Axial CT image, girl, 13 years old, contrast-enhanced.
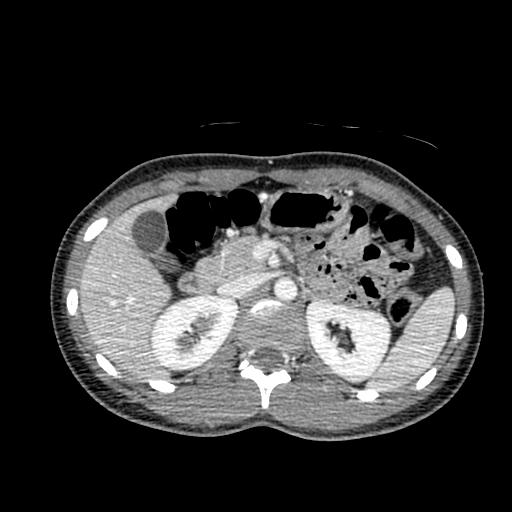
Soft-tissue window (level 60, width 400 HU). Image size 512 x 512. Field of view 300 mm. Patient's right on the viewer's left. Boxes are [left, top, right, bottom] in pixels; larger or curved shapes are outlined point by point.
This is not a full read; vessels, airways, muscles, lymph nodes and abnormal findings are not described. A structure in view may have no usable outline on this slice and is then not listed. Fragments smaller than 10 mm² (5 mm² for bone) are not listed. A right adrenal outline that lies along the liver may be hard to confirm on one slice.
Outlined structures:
Liver: outline 171,193 178,195 165,210 146,209 131,223 130,233 136,250 150,262 170,290 169,301 154,318 149,333 151,353 169,375 143,378 118,366 94,341 82,311 81,280 92,247 111,223 129,208
Gallbladder: outline 154,209 160,211 164,217 166,226 164,248 175,255 178,259 181,266 177,272 167,272 158,267 150,258 140,252 134,241 132,230 135,219 140,214
Right kidney: outline 208,295 227,296 237,303 237,314 227,336 218,349 198,367 186,371 165,368 156,359 150,343 157,318 165,309 182,299
Large intestine: outline 240,187 254,192 261,203 260,221 257,224 249,227 231,226 220,230 211,245 204,247 185,263 166,248 168,227 164,213 181,193 225,192; [369, 204, 424, 260]; [386, 284, 422, 328]
Duodenum: [177, 272, 215, 294]
Pancreas: outline 247,236 257,236 260,238 251,246 251,256 256,262 266,262 267,267 264,270 241,275 218,286 194,271 195,264 201,258 216,254 229,242
Spinal canal: [255, 346, 283, 371]
Stomach: outline 289,189 294,191 321,189 337,192 349,200 349,211 344,220 330,232 308,230 277,233 271,231 262,224 264,206 273,194
Small intestine: outline 352,204 368,209 370,236 391,255 411,262 414,267 412,280 397,285 380,305 373,307 353,307 318,300 296,265 294,235 335,231 349,215
Left adrenal gland: [302, 287, 316, 300]
Left kidney: outline 312,302 370,310 387,319 390,326 387,350 379,365 364,381 352,383 342,378 314,350 306,319 306,308
Spleen: outline 442,287 448,287 453,292 454,308 447,339 436,360 418,377 402,387 391,391 368,390 367,382 382,364 418,308 431,293
Bones: [66, 289, 78, 314]; outline 101,218 105,218 107,220 105,227 93,238 86,241 84,239 84,235 87,229 96,220; [96, 354, 119, 377]; [147, 379, 175, 392]; outline 245,359 247,360 249,365 252,365 261,370 266,376 275,371 284,369 290,377 289,381 285,383 280,383 272,389 269,395 269,403 266,408 264,408 261,404 261,395 257,384 252,379 245,378 240,374 241,370 239,366; [244, 300, 300, 354]; [356, 390, 378, 401]; [415, 368, 436, 389]; [446, 245, 462, 268]; [455, 314, 466, 338]
Skin surface: outline 326,150 360,154 391,166 434,198 467,235 483,275 483,332 471,370 451,399 428,417 408,427 341,440 307,439 263,426 221,435 185,435 133,423 97,403 68,368 56,342 50,316 52,267 60,241 74,217 122,173 159,156 226,152 274,157